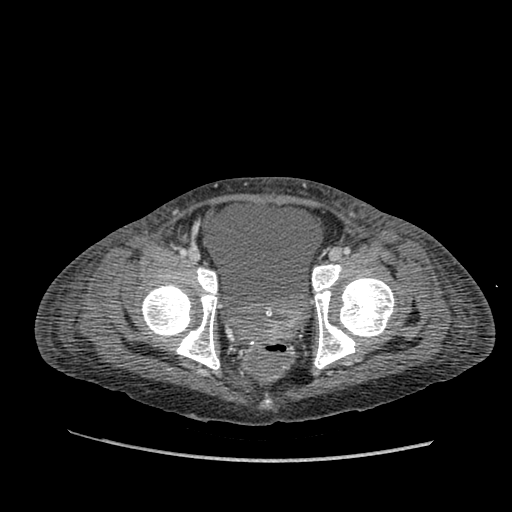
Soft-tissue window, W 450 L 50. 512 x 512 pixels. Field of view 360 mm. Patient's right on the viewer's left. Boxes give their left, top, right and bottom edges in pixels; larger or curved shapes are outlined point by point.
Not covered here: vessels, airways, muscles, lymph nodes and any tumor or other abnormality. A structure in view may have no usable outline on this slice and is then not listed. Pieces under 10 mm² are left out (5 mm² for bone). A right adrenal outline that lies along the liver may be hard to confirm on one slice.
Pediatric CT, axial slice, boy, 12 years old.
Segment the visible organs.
The right femoral head is at left=142, top=286, right=190, bottom=335. Urinary bladder at outline (286, 300) (307, 300) (309, 303) (305, 322) (295, 337) (291, 339) (252, 339) (242, 342) (235, 339) (226, 312) (229, 307). Rectum at left=243, top=340, right=295, bottom=384. The left femoral head is at outline (361, 278) (373, 278) (382, 281) (391, 290) (394, 298) (392, 312) (387, 318) (383, 330) (373, 335) (353, 333) (342, 323) (339, 317) (340, 310) (344, 306) (342, 294) (345, 288) (353, 281). Other bones: outline (199, 268) (213, 272) (216, 278) (217, 287) (214, 294) (216, 306) (212, 326) (214, 351) (219, 362) (219, 366) (216, 369) (176, 351) (181, 341) (192, 330) (196, 330) (201, 325) (203, 319) (204, 312) (201, 298) (203, 295) (207, 295) (210, 292) (206, 291) (197, 280) (197, 270); outline (330, 264) (334, 266) (337, 264) (340, 266) (340, 270) (338, 278) (329, 287) (319, 291) (322, 293) (327, 290) (330, 293) (327, 320) (329, 324) (341, 330) (355, 342) (355, 350) (353, 353) (349, 353) (318, 368) (314, 362) (320, 336) (315, 300) (317, 292) (312, 284) (312, 273) (314, 268). Outer skin contour at outline (264, 176) (300, 178) (331, 186) (432, 236) (461, 264) (483, 293) (495, 329) (490, 352) (452, 378) (370, 409) (266, 425) (190, 419) (146, 405) (119, 391) (66, 375) (43, 358) (34, 331) (38, 307) (53, 280) (77, 256) (115, 230) (194, 188) (219, 180).